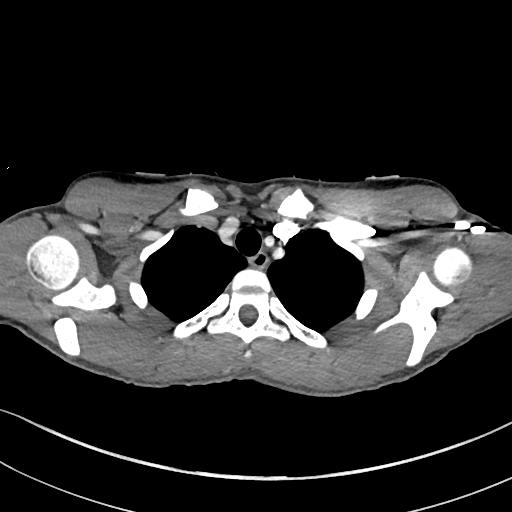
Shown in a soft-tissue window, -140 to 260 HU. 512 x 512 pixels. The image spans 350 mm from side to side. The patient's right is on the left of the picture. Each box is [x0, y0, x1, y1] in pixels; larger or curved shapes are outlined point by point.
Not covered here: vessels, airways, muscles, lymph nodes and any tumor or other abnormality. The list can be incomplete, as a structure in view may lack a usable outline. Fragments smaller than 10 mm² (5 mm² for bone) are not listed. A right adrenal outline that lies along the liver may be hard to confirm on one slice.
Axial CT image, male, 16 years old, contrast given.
Anatomy:
[{"structure": "vertebral canal", "location": ["[239, 304, 257, 324]"]},
{"structure": "right lung", "location": ["outline 185,226 212,232 246,265 234,273 208,305 194,315 177,321 150,302 142,285 142,273 148,259"]},
{"structure": "left lung", "location": ["outline 317,229 326,232 340,248 352,255 361,266 363,275 361,295 354,309 322,331 305,325 289,312 268,278 270,265 286,254 289,240 307,230"]},
{"structure": "esophagus", "location": ["[248, 250, 269, 270]"]},
{"structure": "bone", "location": ["[27, 236, 78, 290]", "[52, 278, 115, 310]", "[54, 318, 79, 355]", "[129, 282, 146, 308]", "outline 171,230 173,232 169,239 142,261 140,259 140,254 143,249 155,242 160,237 167,234", "outline 244,270 263,273 270,287 267,300 269,302 272,297 276,298 297,321 321,335 325,345 315,347 302,341 270,310 268,314 271,321 287,331 289,335 287,338 282,340 259,335 245,342 228,331 210,332 208,326 226,314 230,308 229,303 188,336 180,338 174,334 179,324 194,317 222,294 227,294 231,299 234,278 with a hole 245,303 254,305 258,310 256,322 248,328 238,318 238,310", "[181, 189, 217, 215]", "[278, 189, 313, 218]", "outline 330,234 342,236 358,244 361,247 364,254 363,258 358,258 353,253 338,244", "outline 368,289 374,289 377,292 375,301 369,312 364,317 358,319 356,310 363,294", "outline 421,272 426,274 434,286 440,291 448,293 453,299 443,306 434,307 430,311 430,315 436,325 436,330 427,343 420,359 416,363 408,365 406,362 413,344 411,326 405,322 398,322 379,331 376,330 381,324 390,320 400,311 401,302", "[434, 248, 469, 284]"]},
{"structure": "body surface (skin)", "location": ["outline 98,171 209,174 240,182 283,177 351,182 391,175 431,180 447,189 468,211 510,232 511,318 476,335 408,379 333,397 303,395 245,379 148,387 93,373 61,359 18,330 1,325 0,223 23,210 56,201 77,178"]}]